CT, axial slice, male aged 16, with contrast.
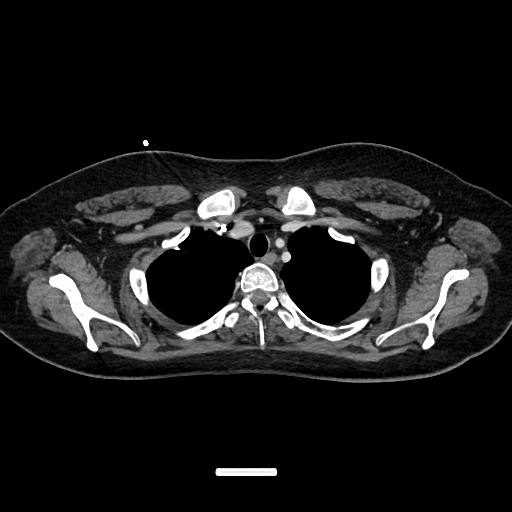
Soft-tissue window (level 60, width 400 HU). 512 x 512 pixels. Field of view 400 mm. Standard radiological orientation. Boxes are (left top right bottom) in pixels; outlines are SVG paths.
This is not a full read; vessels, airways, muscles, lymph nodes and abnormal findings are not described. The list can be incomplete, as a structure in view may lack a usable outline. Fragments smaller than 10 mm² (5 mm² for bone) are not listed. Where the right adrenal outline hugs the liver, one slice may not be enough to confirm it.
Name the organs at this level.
Vertebral canal, right lung, left lung and esophagus.
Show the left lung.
Outline M302 228H318L336 242L356 246L369 261V288L363 302L338 321L321 323L309 317L290 296L280 275L284 265L292 258L288 241Z.
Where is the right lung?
Outline M197 230L240 242L253 260L235 276L231 295L222 307L202 321L183 323L154 304L148 292L146 273L165 252L178 250Z.
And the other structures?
Vertebral canal: outline M257 289L265 291L267 295V300L260 305L256 304L253 300V293Z
Esophagus: (262 252 275 264)
Bone: outline M58 274H64L73 281L80 293L82 301L88 307L103 316L120 322L132 332H135L140 341L139 346L134 343L133 338L126 331L115 323L98 317H92L88 322V327L97 349H90L87 345L88 337L86 332L81 322L72 311L70 302L66 294L61 289L54 287L49 283L50 278Z; outline M133 269L139 270L144 274L147 293L146 303L140 301L132 289L130 283V272Z; outline M186 227L189 229V233L184 239L174 246H162V242L164 240H170L174 238Z; outline M230 304L235 305L225 313L223 319L225 320L231 314L236 313L237 318L231 326H228L223 322L215 329L207 333L197 335L190 339H187L179 335L180 332L193 328L205 322L224 307Z; outline M223 190H229L233 194L234 208L231 213L213 215L206 218L201 217L198 213V207L200 204L206 198Z; outline M258 263L267 266L273 272L277 282L276 289L265 290L260 287H257L249 291H244L242 289L240 282L242 280V274L244 270Z; (242 297 255 315); (260 322 263 343); (265 296 277 310); outline M283 294L286 295L310 320L318 324L339 328L341 326H346L359 320L366 319L367 321L357 331L338 340H331L313 334L301 329L297 325H294L290 328L278 314L279 311L287 312L290 315L291 314V312L283 305L281 301V296Z; outline M293 187L302 189L309 196L315 209L312 214H285L282 211V208L287 203L288 193Z; outline M329 228H332L343 236L352 237L353 242L352 243L349 241H343L334 238L328 232Z; outline M380 259H383L387 265V276L382 286L378 290H375L372 286V265L374 262Z; outline M454 269H465L468 271V275L462 280L454 281L448 287L445 302L434 320L431 336L433 338V343L430 346L426 348L422 346L428 336L429 331L428 326L423 322H418L411 326L403 327L387 336L379 345L376 344V339L378 336L398 328L407 322L417 320L431 311L438 302L444 276L450 270Z
Body surface (skin): outline M348 142L382 144L416 154L511 203V327L494 345L448 371L401 381L355 383L252 372L106 379L57 367L1 335L0 212L15 202L77 170L139 150L180 152L210 159H279Z